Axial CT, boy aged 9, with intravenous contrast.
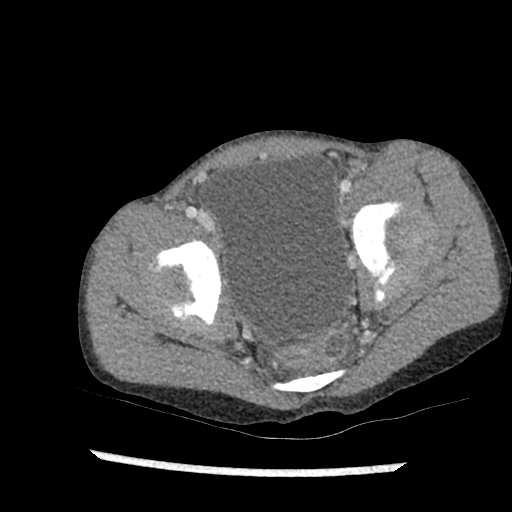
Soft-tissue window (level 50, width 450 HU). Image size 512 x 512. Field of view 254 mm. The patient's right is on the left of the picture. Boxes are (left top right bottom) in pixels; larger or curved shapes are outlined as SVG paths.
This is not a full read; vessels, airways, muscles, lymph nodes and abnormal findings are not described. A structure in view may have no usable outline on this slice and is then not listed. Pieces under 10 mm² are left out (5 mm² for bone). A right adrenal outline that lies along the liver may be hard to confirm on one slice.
Anatomy:
| Label | Position |
|---|---|
| Small intestine | (181 182 198 204) |
| Urinary bladder | outline M312 152L326 155L336 171L339 212L352 274L351 306L344 318L326 331L295 339H263L243 324L233 308L216 220L201 205L198 194L205 179L220 168Z |
| Large intestine | (274 342 318 369) |
| Rectum | (315 328 351 364) |
| Bones | outline M193 241L202 242L211 250L219 273L220 292L211 323H207L195 314L185 317H178L174 314L172 309L175 306H182L195 301L190 289V280L181 264L159 266L158 263V255L163 250L176 248Z; outline M340 370L342 371V373L338 377H336L321 387L311 391H289L275 387L276 384H285L299 378L317 376L320 374L336 372Z; outline M387 202L398 205L397 211L384 223L383 244L388 256L385 266L387 268H393V271L387 280L381 283L379 281L380 277L373 274L367 268L358 254L353 237V223L357 213L363 207Z; (376 290 383 300) |
| Skin surface | outline M269 130L310 131L365 142L414 140L435 146L454 157L476 183L510 248V300L495 336L453 367L366 409L355 413H319L288 423L234 425L217 422L122 393L101 382L84 358L78 330L80 278L93 241L119 209L155 192L205 153L235 138Z |